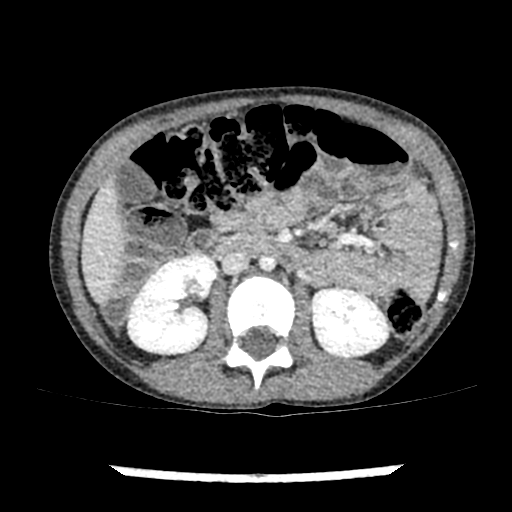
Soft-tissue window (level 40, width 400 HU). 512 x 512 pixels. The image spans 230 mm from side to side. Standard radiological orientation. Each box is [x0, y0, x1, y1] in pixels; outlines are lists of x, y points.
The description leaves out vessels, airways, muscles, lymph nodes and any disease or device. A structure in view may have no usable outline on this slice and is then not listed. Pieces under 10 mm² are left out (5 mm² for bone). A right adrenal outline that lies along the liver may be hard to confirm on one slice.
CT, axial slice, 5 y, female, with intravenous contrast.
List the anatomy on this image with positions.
Liver at outline 109,180 112,181 121,221 123,260 105,300 97,301 90,294 84,279 81,261 82,242 90,207 98,192. Large intestine at outline 262,103 325,108 336,113 342,121 325,131 293,141 276,178 247,198 245,210 183,212 181,215 188,227 184,242 186,252 169,258 146,278 131,300 120,332 114,336 100,305 108,299 125,260 126,240 119,203 148,204 158,194 150,174 129,156 162,131 219,115 234,118; outline 397,288 404,288 417,296 422,300 426,309 426,318 423,326 414,336 406,339 398,338 393,334 383,307 384,299 387,293. The gallbladder is at outline 127,160 137,164 152,180 156,188 156,194 150,201 130,203 123,202 118,198 115,187 115,174 119,166. Right kidney at outline 198,254 213,259 217,268 215,278 204,298 200,297 200,284 195,279 187,281 183,285 186,296 177,300 178,308 175,311 182,314 185,308 194,306 207,317 203,341 191,351 173,355 139,348 127,332 128,313 138,292 164,264 182,256. Duodenum at outline 196,231 203,231 217,237 241,237 265,240 285,249 288,253 288,257 282,258 271,255 251,255 237,250 231,250 222,256 216,256 208,252 193,253 187,249 186,243 189,236. Small intestine at outline 346,120 373,126 396,142 411,157 416,174 437,198 442,219 441,256 435,286 427,300 402,285 389,289 382,299 343,285 314,288 308,284 310,274 306,270 288,270 280,263 291,256 282,244 372,254 389,259 391,251 372,233 388,230 390,217 382,207 366,200 339,201 317,215 281,227 274,239 217,235 212,229 211,215 244,213 248,209 248,200 276,181 295,142 322,134. Spinal canal: outline 257,327 267,328 272,331 276,340 273,351 267,357 260,360 256,360 247,354 243,347 243,340 247,333 252,328. The left kidney is at outline 330,287 355,291 371,300 381,310 388,325 388,336 380,347 353,358 335,356 323,349 313,327 312,299 319,290. The skeleton is at outline 234,341 241,350 255,361 261,361 282,346 285,346 292,360 291,364 287,367 280,365 269,365 262,374 259,386 256,388 253,373 247,365 244,364 230,366 225,359; outline 254,278 273,280 283,286 291,295 294,315 286,336 277,334 266,324 253,325 236,336 233,334 228,321 229,300 234,290 241,283; [438, 292, 445, 300]. The outer skin contour is at outline 266,88 327,88 361,94 412,114 437,134 462,174 473,213 475,245 467,292 450,323 424,356 394,385 366,401 333,407 278,405 250,411 206,411 152,397 121,381 102,366 68,321 50,273 50,232 56,205 68,179 89,148 127,116 185,96.